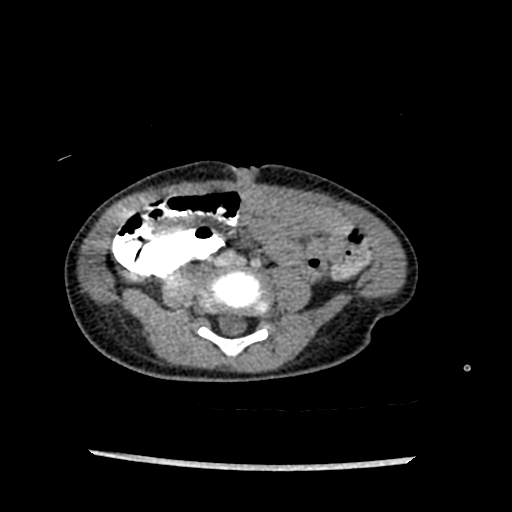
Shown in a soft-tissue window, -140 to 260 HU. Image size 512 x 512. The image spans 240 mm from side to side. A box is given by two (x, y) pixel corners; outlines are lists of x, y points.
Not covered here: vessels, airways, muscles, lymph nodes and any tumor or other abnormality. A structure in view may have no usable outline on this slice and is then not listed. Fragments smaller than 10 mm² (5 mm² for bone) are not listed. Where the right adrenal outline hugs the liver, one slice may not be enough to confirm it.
Axial CT image, boy aged 2, with intravenous and oral contrast.
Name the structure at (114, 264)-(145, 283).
Liver.
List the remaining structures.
Bones: outline (201, 327) (205, 327) (215, 335) (226, 339) (243, 338) (261, 329) (265, 329) (267, 331) (267, 336) (262, 340) (254, 341) (246, 345) (235, 355) (228, 355) (216, 343) (210, 339) (203, 337) (197, 332); (213, 274)-(259, 307)
Skin surface: outline (200, 161) (244, 166) (290, 166) (322, 176) (371, 202) (398, 225) (413, 249) (417, 280) (410, 298) (399, 310) (381, 318) (372, 327) (373, 333) (368, 342) (354, 356) (332, 367) (303, 375) (247, 382) (184, 382) (144, 375) (111, 360) (86, 338) (70, 308) (64, 276) (70, 245) (87, 218) (120, 190) (161, 170)